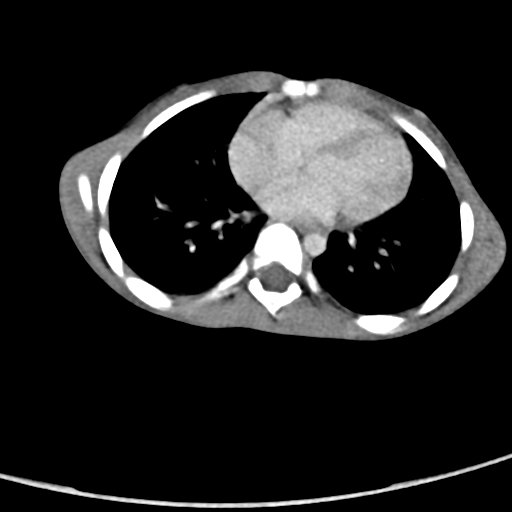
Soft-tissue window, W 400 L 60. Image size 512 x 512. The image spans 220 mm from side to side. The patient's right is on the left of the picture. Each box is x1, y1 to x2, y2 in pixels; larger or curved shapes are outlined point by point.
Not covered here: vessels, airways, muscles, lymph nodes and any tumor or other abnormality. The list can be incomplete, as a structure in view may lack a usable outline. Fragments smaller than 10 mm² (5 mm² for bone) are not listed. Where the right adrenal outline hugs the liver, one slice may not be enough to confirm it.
Axial CT image, 3-year-old female, with contrast.
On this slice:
| Label | Position |
|---|---|
| Right lung | outline [240, 94, 256, 94, 259, 98, 245, 111, 222, 146, 233, 181, 252, 205, 237, 210, 226, 203, 225, 215, 205, 225, 223, 242, 227, 226, 237, 223, 241, 231, 260, 219, 253, 243, 230, 269, 204, 285, 189, 289, 168, 289, 157, 285, 141, 275, 122, 256, 112, 236, 110, 198, 118, 171, 145, 140, 175, 116, 216, 98] with a hole [152, 191, 161, 191, 162, 198, 184, 217, 190, 212, 205, 224, 186, 232, 181, 229, 181, 222, 170, 214, 164, 215, 159, 222, 152, 222, 151, 218, 159, 212, 153, 205] with a hole [190, 233, 198, 245, 193, 255, 181, 243] |
| Heart | outline [312, 102, 353, 108, 382, 122, 400, 137, 409, 153, 411, 172, 405, 193, 396, 203, 355, 223, 319, 223, 277, 213, 259, 203, 239, 183, 229, 163, 230, 146, 239, 129, 268, 110] |
| Thymus | outline [275, 92, 282, 94, 282, 98, 276, 101, 272, 101, 255, 114, 248, 116, 249, 113, 260, 101, 268, 95] |
| Vertebral canal | x1=264 y1=265 x2=287 y2=288 |
| Esophagus | x1=293 y1=221 x2=311 y2=233 |
| Left lung | outline [411, 139, 442, 171, 453, 191, 459, 211, 457, 253, 444, 279, 419, 303, 385, 313, 357, 311, 340, 302, 322, 284, 314, 271, 314, 261, 327, 250, 333, 234, 344, 239, 354, 253, 361, 238, 388, 222, 400, 208, 414, 178] with a hole [382, 234, 387, 239, 384, 246, 390, 252, 388, 257, 380, 256, 374, 248] |
| Left nipple area | x1=414 y1=109 x2=426 y2=118 |
| Bone | x1=78 y1=175 x2=92 y2=210; outline [117, 154, 120, 156, 119, 165, 111, 186, 105, 210, 102, 213, 98, 205, 98, 186, 100, 177, 107, 163, 111, 158]; outline [102, 228, 108, 233, 119, 254, 122, 263, 123, 276, 118, 275, 112, 269, 102, 251, 99, 240, 99, 232]; outline [129, 277, 140, 279, 157, 289, 170, 301, 169, 307, 157, 308, 141, 300, 130, 290, 126, 284, 126, 278]; outline [203, 92, 211, 92, 211, 95, 178, 111, 143, 136, 144, 130, 148, 124, 164, 110, 178, 102]; outline [243, 261, 245, 261, 247, 266, 245, 273, 236, 282, 224, 290, 221, 290, 219, 292, 220, 294, 217, 297, 209, 297, 208, 296, 223, 281, 235, 274]; outline [254, 278, 257, 278, 261, 287, 265, 291, 283, 293, 288, 289, 291, 284, 295, 283, 299, 287, 300, 293, 296, 298, 289, 303, 280, 306, 274, 313, 271, 313, 249, 289, 249, 283]; x1=254 y1=223 x2=301 y2=274; x1=283 y1=81 x2=317 y2=96; x1=307 y1=273 x2=316 y2=291; x1=357 y1=315 x2=403 y2=333; outline [395, 117, 404, 119, 422, 132, 439, 150, 442, 155, 445, 166, 442, 167, 420, 143, 398, 123]; outline [453, 275, 457, 277, 457, 281, 449, 294, 434, 308, 424, 313, 420, 313, 419, 311, 429, 297, 450, 276]; x1=460 y1=202 x2=473 y2=249 |
| Body surface (skin) | outline [250, 69, 297, 77, 335, 77, 354, 81, 396, 98, 424, 114, 445, 138, 505, 234, 508, 253, 492, 280, 446, 317, 411, 333, 379, 340, 314, 338, 241, 328, 201, 327, 147, 311, 112, 289, 84, 259, 66, 227, 59, 199, 60, 178, 66, 163, 80, 148, 114, 129, 164, 92, 198, 78] |